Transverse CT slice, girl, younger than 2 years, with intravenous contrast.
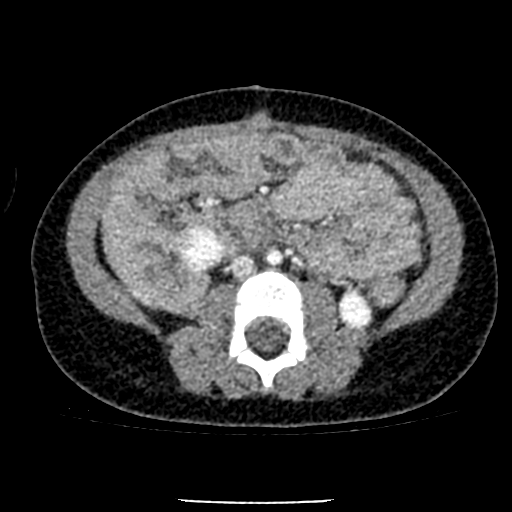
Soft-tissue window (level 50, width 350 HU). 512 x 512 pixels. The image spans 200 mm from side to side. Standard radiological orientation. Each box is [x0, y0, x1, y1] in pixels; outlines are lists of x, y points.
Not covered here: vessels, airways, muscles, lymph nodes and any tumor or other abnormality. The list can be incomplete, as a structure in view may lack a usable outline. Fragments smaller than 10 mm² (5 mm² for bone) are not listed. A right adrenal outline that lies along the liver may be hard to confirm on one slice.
Structures:
- Small intestine: outline 254,130 326,140 340,146 348,160 374,162 387,170 401,192 411,196 416,203 422,240 420,264 386,273 358,287 341,288 317,278 301,254 288,243 275,242 258,255 241,254 230,260 221,237 212,228 198,221 188,221 171,233 169,246 183,268 192,273 205,271 210,275 196,317 167,311 135,287 125,284 106,261 99,231 104,197 114,174 137,151 149,146 179,145
- Liver: [129, 288, 149, 305]
- Right kidney: outline 188,224 198,224 210,229 216,234 221,242 223,252 223,257 218,263 200,271 191,270 182,264 172,247 171,239 175,232
- Left kidney: outline 350,290 358,294 366,302 370,309 370,320 363,327 356,328 349,326 344,321 341,315 340,303 342,296
- Large intestine: outline 393,274 400,274 405,279 405,293 400,300 392,307 387,309 379,309 371,303 367,293 368,287 374,281
- Skeleton: outline 266,272 283,275 297,289 301,299 302,330 306,344 303,358 280,369 268,385 255,369 240,362 230,352 238,293 248,279 with a hole 261,315 283,320 291,331 287,351 269,361 258,357 246,347 243,334 244,327
- Outer skin contour: outline 241,86 322,94 377,112 438,154 477,200 489,228 496,259 498,290 495,315 475,361 435,400 394,417 340,425 263,429 177,424 146,419 105,404 74,383 50,355 36,314 31,251 40,217 57,187 94,147 141,114 185,96